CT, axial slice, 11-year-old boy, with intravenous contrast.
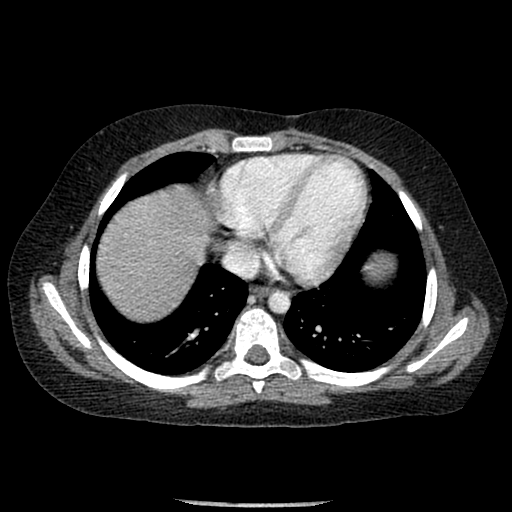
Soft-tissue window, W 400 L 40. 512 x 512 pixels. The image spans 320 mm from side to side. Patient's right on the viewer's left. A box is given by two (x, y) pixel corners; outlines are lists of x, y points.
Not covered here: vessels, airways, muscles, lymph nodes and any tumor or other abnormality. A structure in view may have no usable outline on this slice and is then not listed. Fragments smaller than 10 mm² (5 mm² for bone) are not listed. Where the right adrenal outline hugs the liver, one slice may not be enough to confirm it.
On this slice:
| Structure | Location |
|---|---|
| Right lung | outline (206, 264) (218, 266) (243, 281) (247, 294) (229, 332) (203, 362) (185, 371) (155, 371) (129, 359) (112, 344) (92, 308) (92, 276) (100, 297) (114, 312) (137, 326) (153, 326) (168, 319) (184, 303) with a hole (196, 325) (210, 326) (206, 332) (200, 333) (197, 346) (182, 349) (168, 360) (158, 359); outline (180, 152) (208, 154) (212, 157) (212, 160) (192, 179) (187, 181) (168, 181) (158, 187) (140, 193) (127, 199) (107, 219) (105, 218) (108, 209) (121, 190) (133, 177) (162, 158) |
| Liver | outline (169, 184) (190, 186) (199, 195) (208, 222) (205, 250) (197, 272) (179, 303) (156, 320) (134, 321) (114, 306) (100, 281) (98, 248) (106, 227) (123, 206); (360, 251)-(398, 285) |
| Heart | outline (292, 153) (338, 154) (355, 162) (366, 182) (365, 211) (351, 243) (334, 270) (321, 282) (307, 287) (276, 283) (251, 270) (223, 231) (213, 204) (214, 182) (225, 167) (246, 158) |
| Spinal canal | (249, 347)-(266, 362) |
| Esophagus | (250, 283)-(270, 297) |
| Left lung | outline (372, 172) (393, 191) (417, 234) (425, 269) (421, 315) (405, 342) (384, 361) (358, 371) (334, 369) (299, 349) (288, 336) (284, 320) (292, 301) (300, 293) (319, 290) (333, 276) (358, 238) (374, 201) with a hole (375, 245) (402, 253) (404, 273) (390, 294) (367, 295) (357, 281) (358, 263) with a hole (317, 323) (322, 325) (322, 332) (328, 336) (324, 349) (321, 337) (311, 336) with a hole (356, 332) (363, 339) (375, 341) (360, 342) (350, 335) |
| Bones | outline (45, 284) (50, 284) (53, 286) (69, 317) (75, 326) (88, 339) (88, 347) (86, 347) (77, 338) (69, 324) (50, 303) (44, 290); (78, 247)-(89, 286); outline (123, 175) (125, 176) (125, 178) (119, 191) (110, 204) (100, 213) (100, 204) (105, 195) (114, 183); outline (101, 342) (125, 360) (147, 372) (171, 378) (188, 378) (191, 376) (196, 376) (205, 370) (205, 378) (194, 383) (189, 383) (187, 385) (173, 389) (161, 389) (151, 387) (136, 380) (121, 370) (108, 357) (100, 343); outline (257, 309) (268, 315) (274, 323) (279, 353) (283, 357) (292, 360) (301, 369) (300, 378) (297, 381) (291, 380) (285, 374) (277, 371) (261, 378) (252, 377) (245, 373) (233, 373) (219, 379) (216, 376) (220, 366) (235, 360) (237, 357) (234, 348) (237, 326) (240, 323) (245, 324) (242, 316) (246, 312) with a hole (254, 343) (261, 344) (270, 355) (270, 360) (262, 366) (252, 366) (241, 359); (234, 138)-(271, 150); (254, 381)-(263, 392); outline (303, 361) (337, 372) (362, 373) (373, 372) (377, 370) (383, 371) (376, 378) (367, 383) (353, 386) (342, 386) (324, 381) (319, 381) (310, 377) (304, 368); outline (401, 192) (406, 195) (417, 211) (421, 221) (420, 227) (418, 227) (414, 223) (408, 214) (400, 198); outline (464, 318) (467, 319) (466, 326) (464, 331) (458, 337) (439, 349) (417, 369) (413, 371) (408, 370) (409, 365) (422, 360) (430, 354) (448, 332); (423, 271)-(437, 323) |
| Skin surface | outline (175, 104) (212, 104) (277, 114) (298, 114) (327, 108) (368, 110) (409, 126) (438, 151) (459, 185) (495, 264) (506, 297) (501, 326) (489, 359) (474, 388) (457, 409) (439, 415) (409, 415) (327, 427) (170, 425) (84, 413) (60, 402) (38, 384) (22, 359) (12, 330) (7, 277) (14, 247) (66, 163) (88, 138) (107, 124) (133, 112) |